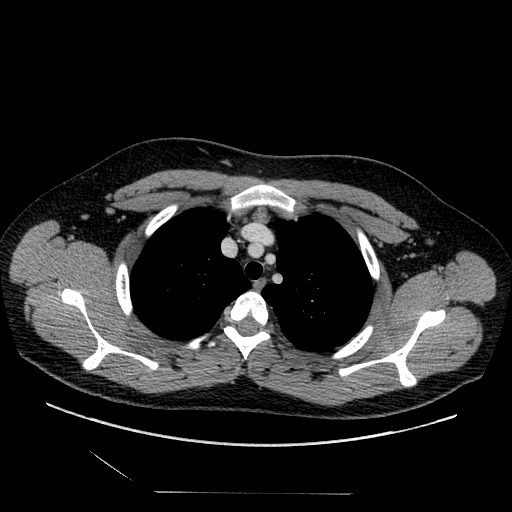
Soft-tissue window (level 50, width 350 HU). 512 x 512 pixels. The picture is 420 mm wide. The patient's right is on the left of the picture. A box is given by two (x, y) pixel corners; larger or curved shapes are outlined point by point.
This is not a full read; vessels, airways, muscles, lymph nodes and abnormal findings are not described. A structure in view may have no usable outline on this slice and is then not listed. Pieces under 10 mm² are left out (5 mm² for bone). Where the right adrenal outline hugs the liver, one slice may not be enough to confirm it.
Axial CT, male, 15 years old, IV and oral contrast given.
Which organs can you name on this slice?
Spinal canal, right lung, left lung, thymus and esophagus.
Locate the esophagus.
At (252, 277)-(266, 290).
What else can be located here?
Spinal canal: (238, 318)-(257, 335)
Right lung: outline (196, 208) (214, 210) (224, 217) (227, 229) (219, 242) (221, 254) (234, 260) (242, 271) (251, 262) (256, 262) (261, 273) (256, 279) (249, 280) (250, 287) (231, 300) (206, 331) (189, 339) (173, 339) (154, 332) (138, 316) (130, 294) (130, 277) (144, 247) (156, 231) (177, 216)
Left lung: outline (309, 216) (323, 216) (342, 229) (361, 255) (371, 282) (371, 304) (365, 320) (346, 341) (326, 351) (297, 347) (282, 330) (274, 308) (262, 294) (269, 284) (280, 284) (284, 280) (276, 264) (280, 249) (276, 225) (279, 222) (296, 224)
Thymus: (252, 207)-(269, 222)
Bones: outline (65, 289) (74, 290) (81, 295) (84, 301) (85, 311) (90, 324) (105, 341) (123, 352) (136, 354) (155, 362) (157, 366) (154, 369) (152, 369) (133, 356) (120, 352) (108, 352) (95, 367) (89, 369) (86, 368) (84, 366) (84, 362) (95, 353) (98, 348) (98, 340) (91, 330) (86, 317) (81, 310) (77, 306) (73, 304) (68, 304) (62, 300) (61, 293); (116, 264)-(131, 313); outline (171, 206) (175, 206) (174, 212) (151, 233) (148, 234) (146, 232) (146, 229) (150, 222) (163, 210); (190, 339)-(200, 347); outline (228, 326) (232, 327) (243, 337) (250, 337) (263, 331) (268, 334) (269, 337) (265, 340) (262, 340) (253, 347) (245, 358) (240, 349) (225, 333) (224, 328); (230, 292)-(267, 324); (232, 185)-(294, 211); outline (369, 326) (372, 329) (371, 333) (366, 341) (357, 350) (346, 356) (335, 357) (335, 355) (341, 349) (350, 343); outline (439, 310) (443, 310) (445, 313) (444, 318) (438, 324) (422, 330) (405, 357) (405, 365) (415, 379) (415, 382) (413, 384) (404, 385) (400, 381) (397, 366) (390, 361) (378, 361) (361, 367) (346, 375) (340, 374) (339, 372) (341, 369) (348, 368) (357, 364) (381, 360) (402, 348) (415, 331) (420, 317) (427, 311); outline (359, 231) (367, 240) (377, 261) (379, 274) (376, 278) (371, 274) (362, 253) (358, 237)
Skin surface: outline (166, 137) (198, 138) (260, 154) (343, 154) (370, 158) (402, 170) (485, 227) (510, 254) (511, 272) (510, 290) (499, 332) (481, 374) (444, 397) (401, 415) (367, 421) (326, 421) (236, 411) (143, 409) (75, 391) (27, 361) (16, 344) (2, 295) (1, 234) (29, 204) (51, 188) (123, 148)